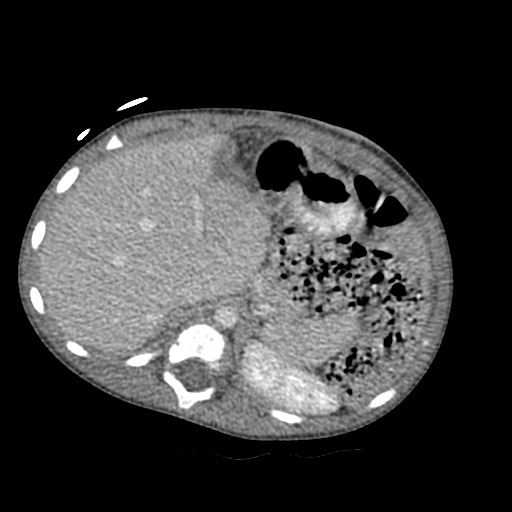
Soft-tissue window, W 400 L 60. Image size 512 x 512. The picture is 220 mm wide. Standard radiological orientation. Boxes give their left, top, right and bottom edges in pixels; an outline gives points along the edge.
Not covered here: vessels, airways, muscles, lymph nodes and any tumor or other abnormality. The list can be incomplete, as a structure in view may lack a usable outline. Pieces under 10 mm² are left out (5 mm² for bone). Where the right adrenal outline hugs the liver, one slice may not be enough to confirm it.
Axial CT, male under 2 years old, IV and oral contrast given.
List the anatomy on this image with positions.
| Structure | Location |
|---|---|
| Liver | outline (211, 135) (227, 137) (213, 158) (212, 171) (240, 185) (262, 206) (269, 222) (265, 251) (248, 289) (226, 297) (176, 303) (144, 342) (123, 353) (95, 351) (67, 335) (54, 322) (44, 302) (40, 258) (50, 220) (68, 190) (90, 167) (121, 152); 63.7 cm² |
| Spinal canal | left=176, top=358, right=208, bottom=389 |
| Left kidney | outline (251, 339) (255, 339) (320, 382) (336, 388) (340, 397) (339, 407) (330, 413) (308, 415) (298, 407) (283, 407) (269, 401) (253, 390) (242, 375) (244, 347) (246, 341); 7.5 cm² |
| Left adrenal gland | left=251, top=315, right=260, bottom=337 |
| Stomach | outline (274, 135) (301, 142) (344, 172) (359, 206) (359, 217) (354, 226) (330, 237) (315, 237) (266, 208) (254, 186) (253, 166) (263, 143); 13.9 cm² |
| Pancreas | outline (263, 271) (268, 272) (275, 278) (284, 292) (301, 308) (307, 317) (312, 320) (318, 320) (331, 314) (334, 314) (334, 316) (315, 324) (298, 327) (287, 325) (264, 316) (254, 305) (255, 283) (258, 276); 3.5 cm² |
| Large intestine | outline (275, 217) (313, 238) (329, 239) (346, 232) (366, 248) (379, 248) (396, 254) (424, 283) (431, 296) (429, 322) (413, 360) (392, 386) (377, 393) (359, 410) (344, 407) (339, 389) (334, 384) (323, 382) (312, 371) (349, 349) (360, 336) (362, 325) (351, 315) (334, 312) (321, 317) (308, 316) (273, 273) (266, 268) (260, 269) (267, 251) (271, 220); 31.3 cm² |
| Spleen | outline (340, 317) (355, 319) (360, 325) (359, 333) (355, 340) (341, 353) (319, 364) (304, 365) (291, 361) (273, 349) (262, 336) (263, 328) (269, 323) (296, 329) (318, 325); 5.9 cm² |
| Small intestine | outline (354, 172) (363, 174) (393, 194) (415, 218) (427, 245) (431, 272) (430, 285) (395, 251) (365, 245) (354, 237) (354, 228) (361, 218) (360, 202) (351, 177); 8.0 cm² |
| Bones | left=30, top=287, right=43, bottom=312; left=31, top=221, right=45, bottom=248; left=56, top=167, right=78, bottom=192; left=67, top=341, right=86, bottom=355; left=109, top=137, right=120, bottom=148; left=126, top=353, right=152, bottom=366; outline (165, 372) (171, 374) (188, 392) (201, 392) (209, 388) (212, 388) (212, 391) (208, 398) (198, 400) (187, 408) (181, 407) (179, 404) (177, 394) (164, 378); left=169, top=324, right=224, bottom=362; left=272, top=410, right=301, bottom=423; left=370, top=390, right=394, bottom=407 |
| Skin surface | outline (184, 109) (285, 112) (350, 130) (394, 158) (432, 204) (449, 249) (452, 273) (449, 314) (439, 346) (421, 378) (380, 417) (356, 429) (325, 437) (247, 439) (136, 405) (105, 391) (67, 367) (36, 332) (20, 296) (19, 258) (28, 222) (44, 191) (76, 152) (111, 126) (140, 114) |